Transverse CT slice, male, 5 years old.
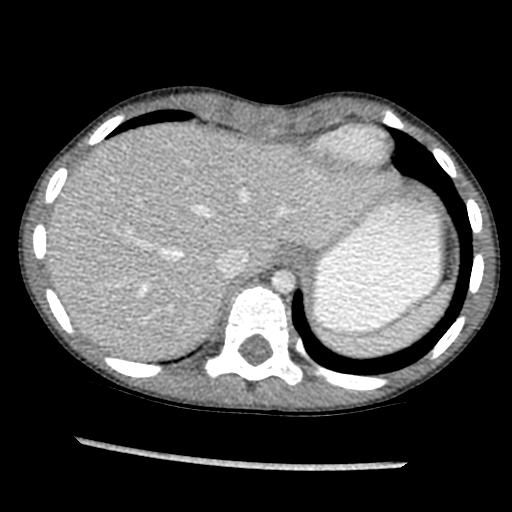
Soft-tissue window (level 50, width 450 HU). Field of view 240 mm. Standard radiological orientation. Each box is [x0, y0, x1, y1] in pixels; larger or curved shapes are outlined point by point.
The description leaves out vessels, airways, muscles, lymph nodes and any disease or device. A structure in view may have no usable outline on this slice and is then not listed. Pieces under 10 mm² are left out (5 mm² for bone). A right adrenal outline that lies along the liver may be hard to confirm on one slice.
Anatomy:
[{"structure": "liver", "location": ["outline 176,122 262,140 295,137 324,165 334,170 359,175 392,168 397,174 367,211 322,250 314,252 292,244 281,246 262,269 246,277 235,288 196,348 176,357 146,358 106,348 89,339 74,324 52,277 48,253 49,227 60,192 91,152 111,138 131,130"]},
{"structure": "right lung", "location": ["outline 162,108 184,110 190,112 194,117 188,121 147,125 131,129 122,133 114,135 112,134 113,131 126,120 139,114"]},
{"structure": "vertebral canal", "location": ["[240, 335, 271, 364]"]},
{"structure": "esophagus", "location": ["[276, 246, 309, 271]"]},
{"structure": "left lung", "location": ["outline 392,129 412,137 431,153 462,200 471,229 469,281 457,316 417,360 382,373 344,373 318,363 306,350 292,320 296,293 301,295 309,328 322,345 340,356 365,360 403,350 427,334 445,314 459,274 460,242 452,218 441,198 430,187 398,169"]},
{"structure": "stomach", "location": ["outline 407,183 423,185 443,206 443,261 438,285 409,311 373,333 350,335 317,327 308,317 305,307 305,275 310,263 358,224 388,193"]},
{"structure": "spleen", "location": ["outline 444,282 450,282 452,288 438,318 417,338 392,351 374,356 346,355 332,349 316,333 321,330 345,337 372,336 412,313"]},
{"structure": "heart", "location": ["outline 356,123 378,127 384,131 388,139 388,151 384,160 378,166 365,172 340,169 325,161 319,154 321,142 334,131 343,126"]},
{"structure": "bone", "location": ["[33, 225, 46, 258]", "[45, 168, 67, 202]", "outline 49,289 56,295 69,318 69,322 72,329 71,332 68,332 61,326 52,312 46,297 46,291", "[89, 116, 122, 144]", "[105, 358, 160, 377]", "outline 257,286 271,290 284,307 288,357 301,371 301,379 293,385 276,375 251,380 235,372 221,373 214,377 207,372 208,360 222,352 228,318 235,301 233,299 244,290 with a hole 254,333 261,334 270,343 273,351 270,358 256,366 250,365 237,351 243,340", "[296, 339, 305, 354]", "outline 319,367 341,374 378,378 384,380 385,382 379,387 371,390 347,389 330,383 323,375 316,373", "[383, 111, 403, 128]", "outline 461,317 463,317 464,322 455,339 438,356 432,357 433,350 437,343 450,327", "[433, 149, 456, 177]", "[467, 199, 482, 232]", "[470, 254, 483, 292]"]},
{"structure": "body surface (skin)", "location": ["outline 178,86 214,88 275,104 330,92 363,92 391,101 437,133 460,157 481,188 493,217 499,246 499,281 495,299 485,320 464,348 436,373 396,397 351,411 309,416 204,411 164,403 112,383 67,351 38,313 22,278 18,238 28,198 56,154 101,114 134,96"]}]